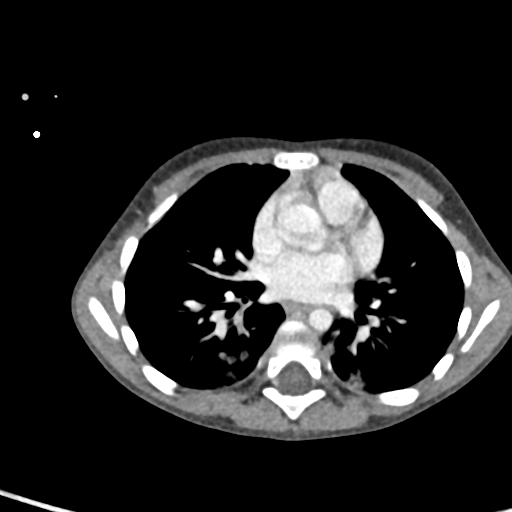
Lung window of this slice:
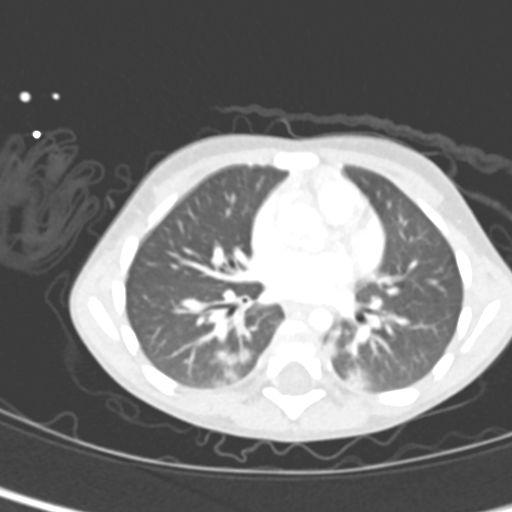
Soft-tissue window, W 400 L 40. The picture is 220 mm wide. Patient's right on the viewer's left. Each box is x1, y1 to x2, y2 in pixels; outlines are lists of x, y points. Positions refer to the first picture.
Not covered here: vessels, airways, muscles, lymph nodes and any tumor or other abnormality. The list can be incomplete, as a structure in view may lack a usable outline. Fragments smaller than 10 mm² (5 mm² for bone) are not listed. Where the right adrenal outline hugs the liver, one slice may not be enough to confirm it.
Pediatric CT, axial slice, male aged 3, with contrast.
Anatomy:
- Right lung: outline [234, 164, 272, 166, 287, 174, 269, 193, 253, 218, 250, 255, 246, 256, 238, 247, 233, 251, 233, 258, 242, 267, 229, 268, 228, 273, 220, 271, 218, 268, 227, 260, 219, 245, 213, 249, 211, 257, 214, 269, 187, 262, 220, 280, 258, 282, 262, 286, 254, 298, 227, 289, 223, 298, 215, 302, 217, 305, 207, 310, 208, 315, 202, 314, 197, 319, 198, 325, 207, 320, 213, 326, 198, 342, 200, 344, 214, 337, 223, 342, 232, 328, 238, 336, 249, 339, 250, 331, 256, 328, 247, 327, 244, 317, 254, 306, 277, 304, 283, 311, 283, 318, 247, 374, 238, 376, 233, 368, 237, 362, 244, 362, 250, 357, 246, 349, 242, 348, 237, 354, 219, 349, 215, 355, 223, 365, 223, 378, 211, 387, 193, 387, 162, 372, 144, 354, 126, 314, 126, 277, 141, 241, 174, 205, 208, 175] with a hole [188, 298, 203, 301, 208, 307, 200, 314, 178, 312, 178, 309, 185, 308, 181, 302]
- Heart: outline [306, 177, 337, 177, 351, 184, 375, 216, 383, 236, 380, 258, 375, 267, 356, 278, 349, 294, 332, 305, 274, 297, 268, 292, 254, 255, 253, 236, 260, 210, 279, 188]
- Spinal canal: x1=278 y1=365 x2=309 y2=393
- Esophagus: x1=288 y1=303 x2=312 y2=313
- Left lung: outline [348, 165, 384, 176, 419, 208, 451, 247, 463, 286, 455, 331, 443, 354, 420, 379, 396, 389, 373, 391, 366, 374, 358, 366, 349, 369, 342, 378, 332, 364, 343, 320, 354, 327, 353, 337, 345, 346, 353, 358, 358, 355, 358, 347, 367, 341, 374, 351, 376, 340, 388, 348, 373, 333, 374, 329, 383, 325, 390, 334, 389, 322, 402, 326, 408, 322, 404, 317, 382, 310, 379, 297, 373, 296, 368, 303, 356, 298, 360, 286, 391, 284, 395, 278, 378, 271, 386, 235, 368, 199, 344, 174, 343, 169]
- Bones: x1=89 y1=298 x2=117 y2=338; x1=112 y1=281 x2=124 y2=313; x1=120 y1=237 x2=137 y2=270; x1=121 y1=326 x2=137 y2=353; x1=143 y1=366 x2=175 y2=394; outline [174, 194, 175, 199, 171, 205, 157, 219, 151, 223, 149, 220, 150, 216, 167, 198]; outline [266, 388, 273, 388, 283, 396, 303, 396, 313, 390, 321, 390, 324, 394, 307, 405, 295, 418, 292, 418, 279, 405, 264, 394, 263, 391]; outline [287, 344, 300, 344, 309, 347, 313, 351, 311, 356, 317, 359, 319, 362, 320, 376, 318, 378, 314, 378, 301, 362, 293, 359, 288, 361, 273, 377, 270, 377, 268, 375, 268, 366, 270, 359, 277, 355, 277, 351, 280, 346, 284, 346]; x1=275 y1=153 x2=317 y2=170; x1=281 y1=321 x2=304 y2=333; x1=380 y1=389 x2=417 y2=405; outline [419, 200, 423, 201, 440, 217, 445, 224, 445, 232, 423, 210, 418, 202]; x1=433 y1=354 x2=452 y2=379; x1=457 y1=251 x2=471 y2=286; x1=458 y1=308 x2=471 y2=337; outline [496, 300, 499, 302, 499, 305, 493, 317, 482, 328, 469, 348, 466, 351, 463, 351, 462, 347, 473, 333, 484, 310, 488, 305]
- Skin surface: outline [224, 137, 286, 140, 368, 138, 401, 146, 430, 162, 451, 183, 493, 248, 510, 265, 510, 344, 466, 384, 419, 413, 381, 429, 339, 437, 278, 440, 229, 433, 178, 417, 133, 393, 102, 365, 80, 334, 72, 312, 74, 288, 90, 257, 146, 179, 178, 152, 200, 142]